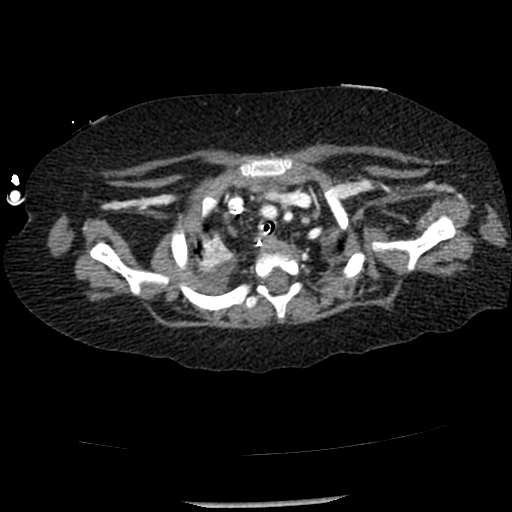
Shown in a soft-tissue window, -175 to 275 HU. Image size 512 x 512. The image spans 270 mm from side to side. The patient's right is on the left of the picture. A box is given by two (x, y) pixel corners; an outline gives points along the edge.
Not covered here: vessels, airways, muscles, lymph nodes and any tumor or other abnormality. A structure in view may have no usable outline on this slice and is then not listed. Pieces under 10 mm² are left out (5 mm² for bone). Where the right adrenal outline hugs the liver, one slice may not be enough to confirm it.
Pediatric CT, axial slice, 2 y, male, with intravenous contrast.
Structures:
- Spinal canal: (267, 270)-(288, 292)
- Right lung: (204, 218)-(211, 227)
- Esophagus: (251, 237)-(271, 247)
- Skeleton: outline (99, 243) (107, 245) (127, 268) (131, 270) (159, 274) (166, 277) (167, 282) (164, 283) (144, 280) (139, 283) (139, 291) (135, 293) (132, 291) (127, 279) (119, 271) (111, 268) (107, 264) (91, 256) (91, 250); (172, 233)-(186, 267); outline (182, 286) (185, 286) (199, 294) (208, 296) (220, 296) (240, 286) (245, 286) (247, 292) (240, 303) (235, 303) (216, 310) (202, 308) (192, 302) (183, 292) (181, 287); (202, 197)-(215, 214); (241, 160)-(291, 176); (246, 298)-(255, 306); (256, 255)-(297, 276); outline (296, 283) (299, 284) (299, 289) (285, 304) (282, 317) (278, 315) (278, 311) (273, 303) (257, 290) (258, 286) (261, 285) (265, 287) (267, 293) (271, 297) (282, 296) (285, 295) (290, 290) (290, 288); outline (333, 188) (336, 189) (338, 196) (337, 200) (346, 214) (347, 225) (344, 228) (341, 227) (339, 224) (325, 195) (325, 193) (328, 190); (344, 253)-(363, 277); outline (442, 217) (446, 217) (451, 221) (455, 231) (454, 234) (451, 237) (440, 240) (422, 252) (416, 259) (412, 268) (408, 268) (410, 255) (407, 250) (395, 247) (385, 249) (375, 249) (373, 247) (374, 242) (389, 243) (416, 240) (420, 238) (433, 223)
- Outer skin contour: outline (339, 84) (374, 86) (404, 96) (461, 126) (483, 143) (510, 212) (510, 297) (501, 306) (483, 312) (451, 331) (423, 335) (363, 353) (337, 355) (306, 367) (246, 372) (196, 369) (166, 359) (81, 343) (44, 323) (16, 295) (1, 269) (0, 253) (6, 241) (26, 223) (26, 177) (49, 152) (84, 125) (136, 104) (172, 96) (267, 92)